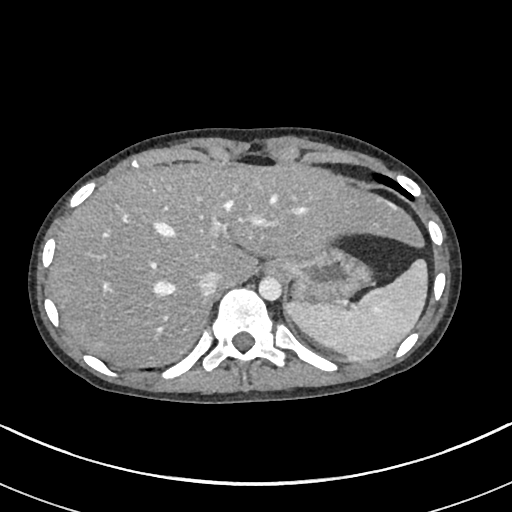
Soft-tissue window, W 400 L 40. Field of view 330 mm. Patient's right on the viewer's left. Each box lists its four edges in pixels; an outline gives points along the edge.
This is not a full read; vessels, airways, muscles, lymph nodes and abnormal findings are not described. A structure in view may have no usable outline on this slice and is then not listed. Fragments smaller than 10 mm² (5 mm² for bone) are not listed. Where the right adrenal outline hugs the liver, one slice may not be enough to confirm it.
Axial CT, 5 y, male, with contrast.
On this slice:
- Spinal canal: left=233, top=332, right=253, bottom=350
- Left lung: left=377, top=176, right=405, bottom=194
- Esophagus: left=263, top=260, right=288, bottom=273
- Liver: outline (186, 163) (289, 167) (327, 176) (397, 206) (416, 226) (423, 244) (416, 246) (374, 233) (351, 232) (338, 235) (296, 259) (254, 253) (258, 259) (256, 267) (223, 283) (215, 291) (197, 335) (180, 356) (167, 363) (143, 367) (129, 367) (102, 359) (69, 337) (49, 293) (47, 276) (58, 234) (70, 215) (108, 182) (141, 169)
- Spleen: outline (420, 259) (425, 263) (427, 274) (421, 311) (410, 330) (392, 348) (377, 357) (351, 359) (320, 343) (302, 330) (286, 309) (290, 300) (333, 303) (348, 309) (370, 291) (389, 285)
- Stomach: outline (330, 247) (338, 248) (365, 263) (372, 273) (369, 282) (349, 297) (341, 299) (310, 301) (292, 297) (293, 280) (288, 275) (290, 262) (302, 260)
- Skeleton: left=42, top=239, right=54, bottom=266; left=44, top=299, right=58, bottom=325; outline (91, 183) (94, 185) (91, 193) (80, 203) (72, 206) (71, 199) (74, 194) (82, 187); outline (86, 355) (98, 359) (115, 375) (108, 375) (102, 373) (90, 366) (84, 360) (84, 356); outline (204, 332) (207, 332) (210, 337) (209, 346) (206, 350) (186, 371) (171, 378) (165, 378) (163, 376) (163, 373) (188, 356) (198, 344); outline (240, 289) (252, 291) (264, 304) (271, 322) (269, 331) (273, 336) (272, 345) (283, 353) (283, 364) (278, 365) (259, 356) (248, 360) (226, 356) (215, 367) (207, 370) (203, 365) (204, 359) (219, 343) (213, 326) (218, 318) (220, 304) (229, 292) with a hole (241, 330) (249, 332) (255, 339) (253, 346) (243, 355) (231, 342) (232, 337); outline (281, 325) (284, 326) (304, 347) (318, 356) (331, 362) (335, 365) (336, 368) (330, 371) (322, 370) (300, 358) (293, 349) (277, 345) (276, 332) (278, 330) (278, 327); outline (412, 334) (417, 334) (417, 339) (414, 344) (405, 353) (400, 356) (397, 356) (397, 351) (403, 341); outline (398, 176) (404, 176) (414, 182) (420, 190) (419, 194) (414, 195) (403, 187) (397, 180); left=428, top=221, right=442, bottom=244; left=434, top=273, right=445, bottom=299
- Outer skin contour: outline (286, 126) (327, 130) (367, 142) (407, 166) (435, 195) (453, 226) (461, 258) (457, 303) (436, 345) (411, 367) (365, 387) (318, 397) (245, 403) (184, 403) (115, 393) (91, 384) (61, 362) (36, 326) (28, 293) (28, 270) (34, 241) (46, 216) (60, 198) (94, 167) (148, 138) (200, 128)